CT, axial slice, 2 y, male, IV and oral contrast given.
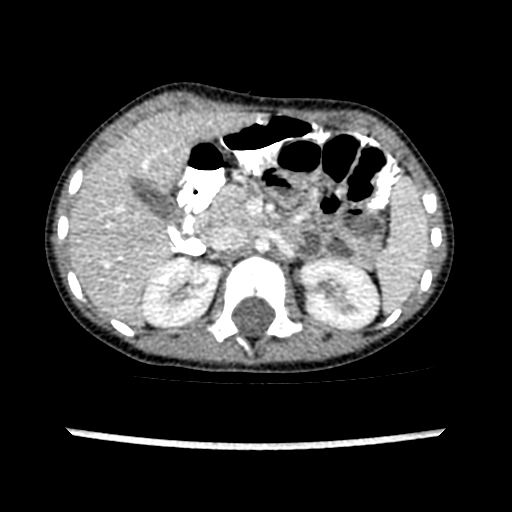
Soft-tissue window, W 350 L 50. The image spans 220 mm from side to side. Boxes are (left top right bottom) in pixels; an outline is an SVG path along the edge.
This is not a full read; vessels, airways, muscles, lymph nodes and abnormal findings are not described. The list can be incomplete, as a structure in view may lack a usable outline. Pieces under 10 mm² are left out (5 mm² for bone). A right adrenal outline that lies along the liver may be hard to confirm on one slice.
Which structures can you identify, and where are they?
[{"structure": "liver", "location": ["outline M171 111L243 112L252 113L255 118L229 132L194 140L170 188L137 175L128 178L144 204L163 222L170 249V255L154 268L143 288L140 307L144 323L137 325L102 310L86 292L71 261L70 214L82 181L101 155L140 122Z"], "area": "30.7 cm²"},
{"structure": "gallbladder", "location": ["outline M132 177L142 178L153 182L162 188L170 196L173 205V216L170 219L167 220L161 218L146 204L131 184L130 178Z"], "area": "1.9 cm²"},
{"structure": "right kidney", "location": ["outline M179 256H185L196 263L219 267L214 293L206 310L198 318L172 327L152 325L143 313L144 292L154 271L161 264Z"], "area": "7.6 cm²"},
{"structure": "large intestine", "location": ["outline M271 113H283L376 138L405 168L391 188L387 204L380 209L366 205L374 196L377 177L388 163L387 154L379 145H363L361 139L350 132L332 134L322 142L312 137L285 139L277 151L260 159L257 175L228 153L225 184L208 207L198 212L193 220L192 229L205 245V250L200 255L172 252L165 223L176 216L172 189L193 144L232 133Z"], "area": "16.1 cm²"},
{"structure": "duodenum", "location": ["outline M218 210L254 218L271 219L283 226L299 223L317 226L321 230L323 239L321 253L311 258L300 256L295 253L279 232L264 225L246 226L229 224L225 225L215 234L203 238L200 235L198 226L200 217Z"], "area": "4.2 cm²"},
{"structure": "pancreas", "location": ["(211 184 247 212)"], "area": "1.3 cm²"},
{"structure": "small intestine", "location": ["outline M344 133L356 136L361 146H378L387 159L374 180L371 198L364 204L369 210L379 211L386 223L385 235L371 271L344 259L324 255L325 236L319 225L307 221L279 222L281 209L275 199L250 193L230 179L237 164L256 178L260 173L261 160L278 152L284 142L310 138L323 144L328 138Z"], "area": "22.2 cm²"},
{"structure": "spinal canal", "location": ["(232 297 273 333)"]},
{"structure": "left kidney", "location": ["outline M322 258L337 259L351 264L365 272L373 282L379 298V308L366 325L357 329L334 327L321 322L306 309L305 288L300 280L301 269L309 262Z"], "area": "8.1 cm²"},
{"structure": "spleen", "location": ["outline M405 176L411 180L426 217L427 254L412 291L396 308L385 313L377 260L386 248L390 236L391 193Z"], "area": "8.3 cm²"},
{"structure": "bones", "location": ["(58 216 68 239)", "(68 272 82 298)", "(69 170 82 193)", "(111 319 133 335)", "outline M251 257L262 258L278 267L284 279L283 305L287 318L294 324H300L301 328L282 337L269 334L267 331L276 313L265 298L256 294L257 290L254 288L253 294L242 298L231 312V320L237 331L218 341L209 328L223 311L227 278L234 267Z", "(238 338 251 355)", "(383 309 400 325)", "(420 270 431 290)", "(423 193 436 213)", "(431 228 441 246)"]},
{"structure": "skin surface", "location": ["outline M177 82L202 83L279 98L346 100L373 108L392 120L412 141L434 173L452 218L450 271L439 297L428 312L398 339L363 359L334 369L291 375L207 373L149 365L113 349L80 325L62 301L46 258L45 225L52 193L68 161L99 125L141 94Z"]}]